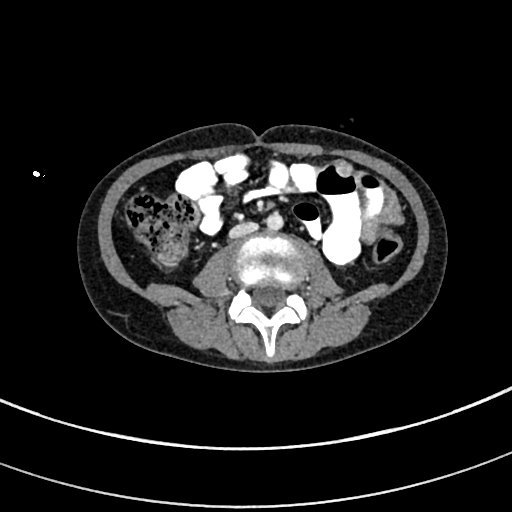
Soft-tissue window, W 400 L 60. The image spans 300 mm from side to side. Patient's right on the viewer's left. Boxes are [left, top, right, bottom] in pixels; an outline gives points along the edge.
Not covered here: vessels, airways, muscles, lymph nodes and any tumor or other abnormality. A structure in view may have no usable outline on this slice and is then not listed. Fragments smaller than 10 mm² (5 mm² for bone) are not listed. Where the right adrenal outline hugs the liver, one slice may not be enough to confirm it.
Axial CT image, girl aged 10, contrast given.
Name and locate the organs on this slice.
[{"structure": "large bowel", "location": ["outline 140,192 149,192 162,201 171,194 181,194 189,198 199,210 200,218 194,231 189,232 187,253 175,267 164,267 149,248 135,238 125,219 126,202", "[372, 226, 403, 264]"]},
{"structure": "small bowel", "location": ["outline 235,153 244,153 250,157 251,163 248,168 250,174 242,182 230,187 226,186 221,175 217,177 218,182 214,186 214,191 224,197 219,209 223,223 216,234 207,235 198,227 202,218 201,210 191,197 175,189 176,178 182,170 192,164 205,160 214,163 220,158", "outline 271,159 288,166 293,163 321,166 333,159 346,160 355,169 380,177 393,190 404,221 399,226 384,225 371,245 361,244 361,251 355,259 343,265 332,263 322,252 322,241 313,239 306,226 292,213 296,202 313,202 319,209 324,230 332,217 328,203 317,193 276,194 240,202 245,191 266,185"]},
{"structure": "bone", "location": ["outline 240,291 245,292 250,298 252,306 269,319 286,305 288,297 296,295 303,301 305,306 305,316 295,323 283,323 278,328 275,335 273,353 271,355 266,352 264,340 260,331 252,323 236,321 229,314 232,301", "outline 253,263 258,266 264,266 270,270 277,268 286,272 291,278 289,281 284,282 270,274 254,283 247,284 241,279 240,275 246,265 250,265", "[242, 237, 292, 257]"]},
{"structure": "body surface (skin)", "location": ["outline 224,122 244,126 256,134 284,124 307,124 336,130 392,154 429,187 445,222 447,261 433,304 408,331 388,343 327,365 298,371 252,373 200,365 145,349 117,333 100,316 84,287 76,252 80,217 92,191 113,168 133,154 181,132"]}]